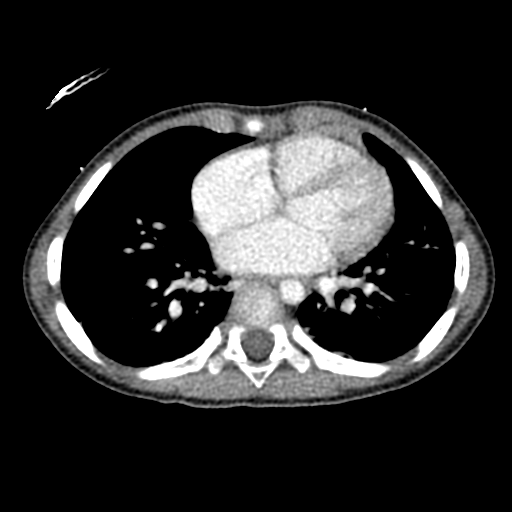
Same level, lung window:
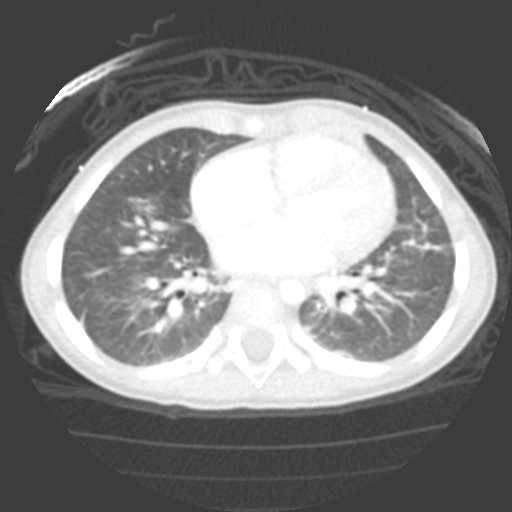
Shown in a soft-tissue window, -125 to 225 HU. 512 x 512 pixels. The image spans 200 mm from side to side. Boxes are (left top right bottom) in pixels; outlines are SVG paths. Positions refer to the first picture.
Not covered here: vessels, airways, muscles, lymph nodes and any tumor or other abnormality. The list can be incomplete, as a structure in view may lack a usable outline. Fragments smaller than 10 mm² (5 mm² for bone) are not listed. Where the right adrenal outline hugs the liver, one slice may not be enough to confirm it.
Axial CT, male, younger than 2 years, with intravenous and oral contrast.
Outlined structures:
[{"structure": "spinal canal", "location": ["outline M255 326L267 330L273 338V347L265 356L261 358H253L248 355L242 345V340L245 333Z"]},
{"structure": "right lung", "location": ["outline M181 127L238 134L248 140L210 158L194 174L189 189V221L205 240L212 265L208 270L200 268L195 276L185 270L180 277L167 282L161 295L167 296L177 290L188 295L224 292L230 296L229 303L222 318L191 351L146 365L122 363L94 344L83 323L68 306L61 277L64 243L80 211L127 154L154 136Z with a hole M148 277H155L160 286L155 290L148 288L144 284Z with a hole M173 297L182 301L184 312L179 319L168 322L157 332L154 327L165 317L167 304Z"]},
{"structure": "left lung", "location": ["outline M366 135L383 143L407 165L442 216L455 256L451 291L441 314L413 346L381 361L359 359L342 349L327 347L298 317L301 304L311 296L316 298L315 307L319 311L351 315L356 309L359 293L366 297L374 293L383 294L370 277L380 276L386 269L359 264L379 245L396 221L395 191L386 167L366 145Z"]},
{"structure": "heart", "location": ["outline M303 134H319L336 140L364 154L383 170L392 192V210L386 228L357 256L316 273L275 275L218 267L194 211L192 187L196 176L230 154Z"]},
{"structure": "esophagus", "location": ["(242 273 270 284)"]},
{"structure": "bones", "location": ["(47 237 62 284)", "outline M58 303L63 304L80 325L91 344L94 354L99 361H95L87 356L76 346L67 335L56 313V306Z", "outline M107 163H109L110 166L106 173L86 201L77 210L75 208V202L80 192L91 177L102 166Z", "outline M216 327L219 330L221 338L220 341L199 369L188 371L180 375L159 379H147L140 376V372L148 368L167 362H172L192 353L205 342Z", "outline M276 324L283 327L290 345L301 358L307 359L309 364L307 368L301 372L288 358L283 357L270 372L269 382L257 386L246 376L245 372L235 360L224 356L223 353L228 346L229 333L234 327L242 328L243 330L239 333V343L246 357L245 363L263 367L272 362L270 354L274 348L275 339L270 328Z", "outline M296 325L316 345L330 353L357 362L384 366L386 369L378 375L370 377L340 374L328 369H323L317 365L312 354L294 338L292 333Z", "outline M409 160L415 162L427 174L439 194L441 205H438L427 192L413 171L408 161Z", "outline M452 308H454L453 318L440 341L426 355L416 360L415 358L420 351L419 345L422 340L439 319Z", "(455 242 469 291)"]},
{"structure": "skin surface", "location": ["outline M299 100L340 102L386 121L441 171L469 208L491 251L494 286L485 315L464 345L440 367L409 385L354 401L310 407L199 408L152 401L106 387L73 366L53 346L32 315L24 292L23 266L36 230L81 171L121 134L167 110L201 102L271 104Z"]}]